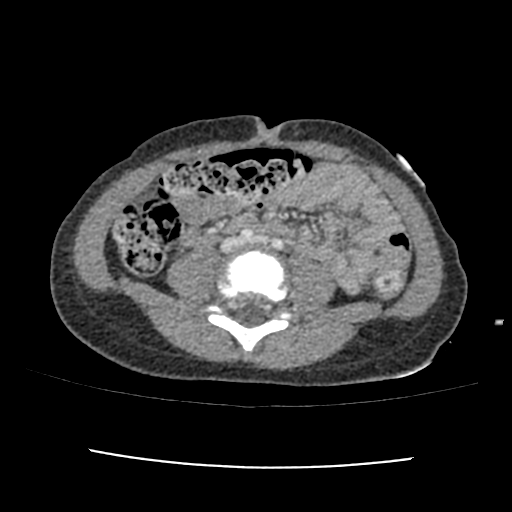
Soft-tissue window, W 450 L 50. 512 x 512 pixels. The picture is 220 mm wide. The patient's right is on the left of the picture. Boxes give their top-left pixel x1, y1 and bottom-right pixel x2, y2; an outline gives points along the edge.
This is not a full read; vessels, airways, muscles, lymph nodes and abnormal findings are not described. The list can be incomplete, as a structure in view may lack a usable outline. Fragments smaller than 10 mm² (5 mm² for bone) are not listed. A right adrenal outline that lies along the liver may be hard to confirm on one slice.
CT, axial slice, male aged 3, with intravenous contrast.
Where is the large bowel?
Outline [256, 146, 295, 148, 313, 158, 313, 167, 305, 177, 250, 205, 244, 205, 231, 195, 178, 196, 176, 202, 184, 222, 184, 232, 181, 241, 169, 251, 164, 267, 148, 277, 135, 275, 124, 267, 112, 236, 112, 226, 125, 205, 152, 193, 158, 178, 172, 164, 213, 152]; x1=372 y1=267 x2=406 y2=299.
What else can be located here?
Small bowel: outline [322, 160, 351, 162, 368, 174, 409, 231, 412, 251, 407, 267, 382, 265, 369, 277, 366, 290, 351, 295, 331, 274, 291, 249, 283, 236, 267, 231, 244, 228, 222, 237, 207, 250, 181, 247, 187, 224, 179, 198, 233, 197, 241, 205, 249, 207, 305, 179, 316, 162]
Bone: x1=208 y1=306 x2=220 y2=312; outline [283, 313, 289, 314, 289, 316, 285, 319, 288, 323, 287, 326, 282, 330, 270, 332, 264, 335, 255, 343, 251, 350, 244, 349, 242, 344, 228, 330, 213, 324, 208, 319, 211, 314, 224, 315, 244, 327, 252, 328, 260, 326, 273, 319, 280, 320, 282, 318, 281, 315]; x1=219 y1=251 x2=285 y2=301
Body surface (skin): outline [235, 115, 273, 123, 298, 119, 339, 122, 376, 140, 415, 171, 455, 245, 466, 282, 466, 297, 459, 320, 426, 365, 403, 377, 328, 387, 172, 380, 138, 373, 110, 361, 83, 343, 66, 326, 52, 296, 51, 255, 62, 222, 86, 189, 102, 173, 156, 134, 188, 122]